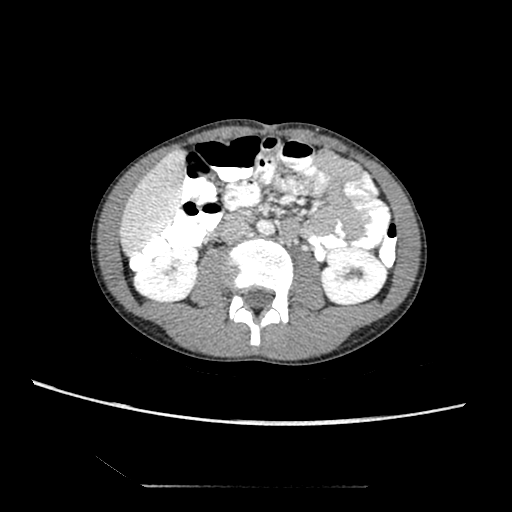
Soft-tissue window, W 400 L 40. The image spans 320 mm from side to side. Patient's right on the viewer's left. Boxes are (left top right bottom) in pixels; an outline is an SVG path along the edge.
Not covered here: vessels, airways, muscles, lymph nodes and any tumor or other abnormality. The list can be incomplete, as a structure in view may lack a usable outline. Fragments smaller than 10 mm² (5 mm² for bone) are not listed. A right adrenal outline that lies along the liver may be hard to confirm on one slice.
Axial CT image, male, 10 years old.
Anatomy:
| Structure | Location |
|---|---|
| Liver | outline M174 150H182L184 154V181L173 219L130 257L124 251L120 238L124 207L148 171Z |
| Small intestine | outline M269 135L301 140L318 149L331 148L365 168L377 187L378 198L390 214L374 248L337 245L330 247L324 260L320 261L305 240L281 233L280 223L284 218L307 220L331 196L328 189L320 198H311L288 195L266 187L254 208L232 213L223 197L224 186L254 174L264 138Z |
| Large intestine | outline M248 134L262 136L253 173L248 178L224 185L221 202L225 213L217 225L198 247L188 244L169 247L131 272L128 261L160 235L178 213L185 190V162L190 147L197 142L226 141Z; outline M390 220H393L397 226L395 261L390 268L387 267L379 257V251L384 240Z |
| Right kidney | outline M179 246H191L198 253L197 272L191 290L184 297L168 302L155 300L141 294L134 286L136 273L164 252Z |
| Left kidney | outline M339 247L366 250L384 267V281L379 290L370 298L351 304H339L327 296L321 275L328 265L327 253Z |
| Bones | outline M235 296L241 298L243 303L241 307L251 314L252 321L259 328V343L257 345H253L250 342V327L244 322H235L230 317L229 309L232 300Z; outline M260 238L279 244L288 254L292 267L291 283L286 295L288 319L286 322L281 319L277 323L264 326L261 325V321L272 308L276 293L271 288L256 284L238 287L234 281L240 272L239 265L233 262L230 256L232 249L239 244Z |
| Skin surface | outline M227 119L264 124L299 122L326 128L375 156L406 189L425 233V270L412 303L381 335L349 353L309 365L209 361L183 355L147 337L126 321L106 298L92 265L90 237L96 210L108 187L131 162L151 148L195 128Z |